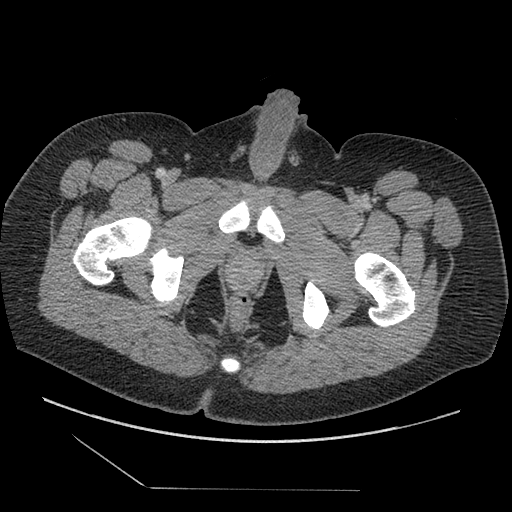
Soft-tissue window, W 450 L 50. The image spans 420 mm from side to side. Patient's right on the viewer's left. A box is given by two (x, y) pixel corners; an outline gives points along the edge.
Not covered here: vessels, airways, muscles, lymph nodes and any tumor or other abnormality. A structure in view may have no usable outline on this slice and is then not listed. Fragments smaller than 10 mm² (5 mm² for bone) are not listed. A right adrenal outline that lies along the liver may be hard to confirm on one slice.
Axial CT image, 15 y, boy, IV and oral contrast given.
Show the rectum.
Outline (235, 291) (241, 291) (246, 293) (249, 297) (250, 305) (247, 314) (239, 329) (236, 331) (232, 331) (229, 323) (229, 299) (231, 294).
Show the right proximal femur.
Outline (125, 217) (141, 218) (148, 222) (152, 230) (148, 244) (139, 253) (107, 259) (105, 265) (114, 273) (109, 282) (97, 284) (88, 281) (78, 272) (73, 261) (79, 243) (92, 228).
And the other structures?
Prostate: outline (239, 248) (243, 248) (255, 254) (261, 259) (263, 263) (263, 274) (261, 282) (255, 287) (237, 288) (230, 286) (225, 282) (226, 266) (235, 251)
Left proximal femur: outline (367, 251) (379, 254) (397, 266) (404, 273) (409, 286) (415, 293) (413, 312) (388, 326) (378, 325) (370, 318) (369, 308) (377, 307) (378, 304) (354, 274) (353, 266) (356, 259)
Other bones: outline (162, 248) (164, 248) (167, 251) (167, 254) (172, 258) (176, 258) (179, 256) (183, 258) (180, 282) (178, 285) (176, 297) (167, 302) (165, 300) (158, 300) (152, 293) (151, 287) (154, 275) (150, 258); outline (242, 201) (246, 203) (248, 208) (249, 222) (247, 226) (244, 229) (236, 230) (233, 232) (227, 233) (223, 231) (220, 228) (218, 221) (224, 213); outline (225, 359) (235, 360) (238, 363) (237, 369) (233, 371) (228, 371) (222, 365) (222, 361); outline (268, 206) (270, 206) (279, 220) (284, 233) (284, 238) (278, 242) (267, 237) (259, 231) (257, 227) (257, 223) (262, 211); outline (311, 281) (323, 294) (328, 309) (327, 315) (323, 323) (318, 328) (313, 328) (309, 326) (304, 321) (303, 318) (303, 302) (305, 288) (308, 282)
Outer skin contour: outline (283, 89) (296, 96) (299, 108) (311, 127) (334, 146) (365, 133) (406, 136) (450, 150) (477, 173) (493, 206) (509, 280) (509, 295) (499, 332) (491, 353) (484, 361) (375, 409) (303, 425) (263, 427) (224, 423) (199, 413) (181, 415) (140, 405) (87, 383) (18, 346) (1, 290) (2, 215) (24, 172) (56, 136) (89, 118) (122, 112) (166, 114) (197, 130) (237, 116) (259, 104) (272, 92)